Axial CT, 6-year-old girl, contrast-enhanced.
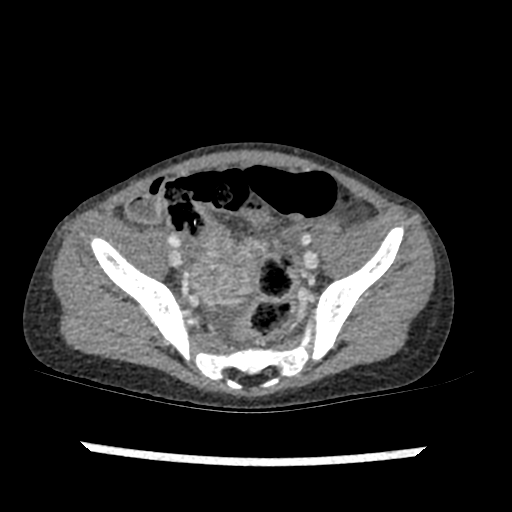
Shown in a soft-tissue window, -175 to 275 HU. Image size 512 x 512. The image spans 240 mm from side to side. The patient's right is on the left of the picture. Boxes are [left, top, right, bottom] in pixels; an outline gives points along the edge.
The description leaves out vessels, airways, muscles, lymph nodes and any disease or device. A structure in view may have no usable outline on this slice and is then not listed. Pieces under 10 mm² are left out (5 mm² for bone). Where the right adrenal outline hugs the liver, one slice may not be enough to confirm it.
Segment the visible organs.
The small bowel is at [123, 176, 164, 226]; outline 252,197 273,214 273,226 267,233 269,247 257,265 253,295 239,307 208,309 192,287 190,272 183,261 184,251 189,243 207,232 214,220 227,224 237,237 243,236 247,227 241,213. Large bowel: outline 241,164 324,169 335,177 341,191 351,195 352,202 319,218 300,221 280,215 253,195 237,215 221,213 204,205 210,224 195,240 187,241 172,232 164,219 162,206 162,186 167,178; outline 277,244 289,248 298,260 299,285 295,321 284,337 264,343 246,342 238,337 238,331 256,296 260,262. The bone is at outline 96,238 107,242 128,263 143,274 160,282 170,291 182,313 189,344 188,357 185,357 165,338 139,302 117,285 105,272 92,248 92,242; outline 307,334 309,335 309,340 305,346 305,350 308,357 301,368 292,375 284,374 282,368 277,364 270,364 256,371 247,371 227,365 221,369 219,377 214,379 205,375 196,363 196,357 201,353 215,356 228,356 246,350 270,350 275,352 292,350 302,343; outline 395,228 402,230 402,237 393,261 357,299 330,348 319,358 314,358 312,354 316,333 316,309 321,295 332,283 363,267. The body surface (skin) is at outline 244,142 280,144 305,150 373,180 422,211 443,244 453,283 451,324 444,345 429,370 406,385 384,391 263,411 242,411 137,393 71,376 40,361 26,340 23,310 36,264 60,222 94,195 174,156 217,144.